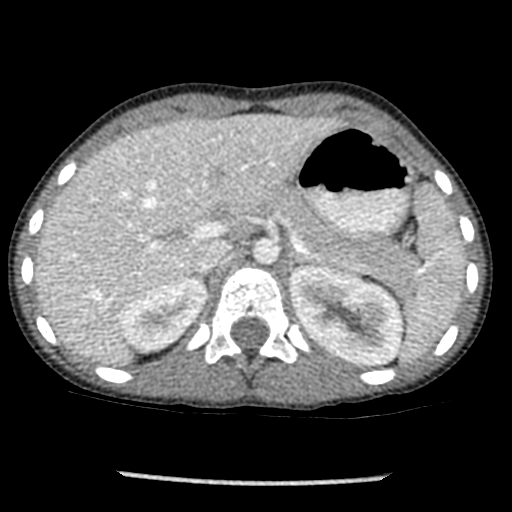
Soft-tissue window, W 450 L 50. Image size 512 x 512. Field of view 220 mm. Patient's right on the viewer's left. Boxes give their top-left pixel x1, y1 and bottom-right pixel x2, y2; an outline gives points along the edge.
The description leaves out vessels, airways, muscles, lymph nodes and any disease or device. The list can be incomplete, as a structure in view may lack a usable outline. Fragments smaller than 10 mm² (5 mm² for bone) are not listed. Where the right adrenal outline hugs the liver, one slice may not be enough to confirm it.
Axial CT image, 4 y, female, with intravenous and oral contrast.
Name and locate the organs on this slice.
Spinal canal: x1=234 y1=318 x2=266 y2=349. Liver at outline [243, 114, 325, 117, 341, 119, 345, 123, 322, 135, 306, 150, 212, 271, 165, 281, 126, 306, 120, 317, 120, 327, 123, 346, 133, 357, 130, 361, 112, 364, 76, 356, 49, 324, 35, 281, 36, 255, 44, 220, 57, 197, 93, 156, 126, 136, 173, 122]; about 72.2 cm² on this slice. Spleen: outline [423, 180, 436, 189, 457, 224, 465, 248, 465, 276, 459, 305, 444, 334, 423, 355, 403, 365, 400, 354, 405, 330, 404, 309, 418, 276, 414, 199, 418, 184]; about 13.8 cm² on this slice. Stomach at outline [349, 124, 363, 125, 384, 137, 411, 168, 414, 183, 403, 227, 372, 235, 337, 232, 302, 200, 297, 174, 304, 157, 327, 133]; about 18.4 cm² on this slice. Pancreas at outline [285, 189, 295, 190, 306, 211, 336, 237, 382, 240, 409, 251, 415, 258, 416, 268, 406, 291, 397, 291, 364, 273, 325, 265, 296, 254, 290, 246, 287, 229, 272, 211, 274, 201]; about 10.5 cm² on this slice. Right kidney: outline [190, 277, 201, 279, 206, 291, 206, 301, 195, 319, 171, 344, 159, 351, 146, 353, 133, 348, 123, 331, 122, 320, 127, 307, 159, 286]; about 8.0 cm² on this slice. Left kidney: outline [305, 266, 349, 273, 377, 285, 392, 296, 400, 316, 401, 335, 391, 358, 376, 364, 349, 362, 322, 347, 308, 334, 290, 300, 291, 274]; about 15.1 cm² on this slice. Skeleton: x1=21 y1=257 x2=33 y2=283; x1=29 y1=209 x2=43 y2=233; x1=37 y1=317 x2=55 y2=343; x1=58 y1=162 x2=75 y2=184; x1=96 y1=367 x2=128 y2=383; x1=189 y1=323 x2=209 y2=347; outline [245, 267, 278, 283, 276, 285, 281, 296, 282, 311, 288, 321, 283, 337, 291, 344, 287, 333, 290, 326, 297, 324, 308, 347, 305, 351, 292, 344, 297, 354, 294, 361, 287, 362, 277, 356, 267, 356, 260, 352, 269, 337, 270, 327, 263, 318, 247, 312, 231, 324, 229, 331, 240, 351, 231, 355, 220, 355, 213, 363, 206, 361, 206, 346, 212, 337, 212, 319, 216, 315, 223, 286, 230, 276, 237, 276, 240, 273, 238, 270]; x1=364 y1=370 x2=393 y2=383; x1=435 y1=170 x2=451 y2=193; x1=435 y1=326 x2=457 y2=355; x1=460 y1=216 x2=474 y2=241; x1=466 y1=263 x2=478 y2=292. Outer skin contour at outline [305, 81, 351, 83, 391, 102, 440, 151, 471, 194, 489, 240, 492, 282, 483, 323, 462, 357, 439, 377, 413, 391, 307, 411, 257, 407, 206, 409, 131, 402, 82, 389, 54, 372, 22, 333, 8, 287, 8, 251, 14, 226, 28, 196, 52, 162, 105, 112, 155, 88, 190, 82, 269, 86].